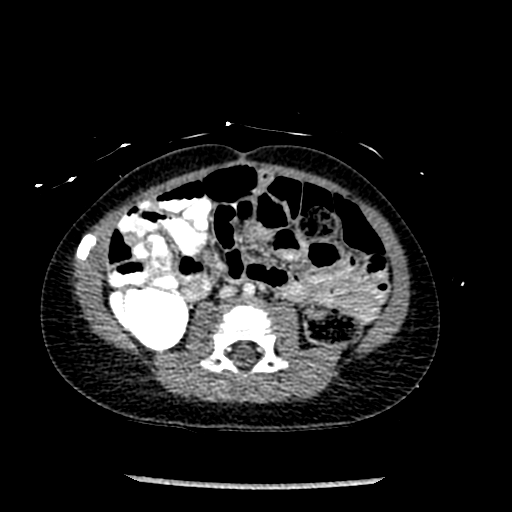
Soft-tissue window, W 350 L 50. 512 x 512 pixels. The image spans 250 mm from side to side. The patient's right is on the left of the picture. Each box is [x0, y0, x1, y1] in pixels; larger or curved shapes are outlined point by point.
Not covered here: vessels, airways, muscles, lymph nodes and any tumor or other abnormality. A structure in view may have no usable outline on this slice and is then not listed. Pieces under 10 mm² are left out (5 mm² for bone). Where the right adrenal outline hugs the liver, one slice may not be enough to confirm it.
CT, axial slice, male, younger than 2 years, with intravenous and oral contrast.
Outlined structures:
[{"structure": "small bowel", "location": ["outline 236,163 250,163 321,184 344,194 360,206 379,234 389,262 390,294 373,323 365,325 337,306 297,306 263,283 242,281 234,284 219,279 208,295 189,309 186,329 174,346 153,350 134,336 124,308 125,290 109,287 106,280 105,252 112,225 134,202"], "area": "area 81.4 cm²"},
{"structure": "large bowel", "location": ["outline 119,289 123,290 122,303 127,328 123,327 119,323 112,313 109,304 108,297 110,293", "[301, 307, 364, 348]"], "area": "area 6.3 cm²"},
{"structure": "bone", "location": ["outline 237,306 251,306 266,313 265,316 269,320 268,332 275,336 272,347 273,354 276,358 286,362 286,367 270,372 253,371 253,368 264,357 266,352 257,342 251,339 237,339 223,349 223,355 232,363 236,371 224,368 218,372 201,364 202,361 209,360 214,352 213,337 221,329 220,325 224,322 224,315"]},
{"structure": "body surface (skin)", "location": ["outline 204,142 238,150 271,144 299,144 317,149 360,173 401,216 423,251 433,276 439,304 439,335 433,359 424,376 397,404 358,423 328,429 221,431 168,427 140,423 117,415 84,397 58,372 46,349 40,320 42,286 58,244 79,216 129,171 175,148"]}]